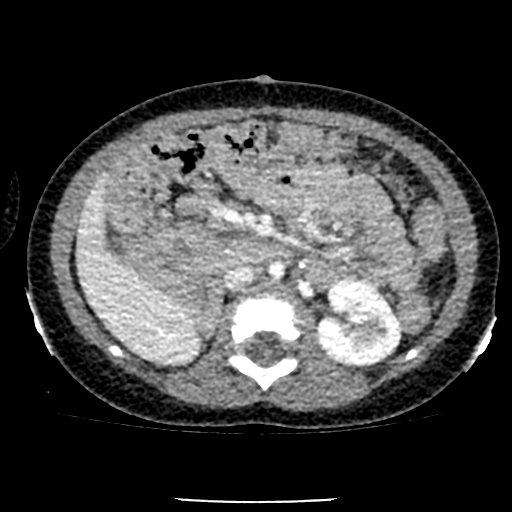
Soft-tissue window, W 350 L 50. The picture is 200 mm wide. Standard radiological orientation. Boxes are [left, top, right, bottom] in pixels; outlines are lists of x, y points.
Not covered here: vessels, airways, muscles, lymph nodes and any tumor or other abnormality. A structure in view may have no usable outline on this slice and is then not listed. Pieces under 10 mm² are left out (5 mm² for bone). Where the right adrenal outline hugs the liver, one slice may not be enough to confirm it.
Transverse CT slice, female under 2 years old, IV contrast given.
Anatomy:
The spinal canal is at outline 260,331 266,331 276,334 280,336 283,340 283,355 280,360 273,365 265,367 259,365 252,360 247,354 247,345 250,338 255,333. Liver: outline 103,176 105,244 127,267 186,311 200,341 198,355 188,363 158,363 126,347 101,322 84,293 76,270 76,238 86,201 97,180; 14.9 cm². Stomach: [381, 174, 413, 205]. The duodenum is at outline 185,223 197,224 221,237 249,238 281,244 293,250 295,255 247,263 229,269 212,267 199,260 188,249 181,232 181,227; 4.4 cm². Small intestine at outline 197,176 221,185 219,197 208,203 205,212 200,217 184,221 179,228 185,249 202,264 223,273 221,313 216,330 205,346 189,311 126,263 107,243 110,235 150,237 172,224 176,220 174,209 158,201 156,194 171,190 177,197 190,189 191,181; outline 340,162 359,166 383,187 394,212 403,221 406,239 424,266 418,283 398,297 359,277 335,281 323,291 316,290 298,268 297,262 309,255 327,260 336,260 342,255 290,233 278,213 252,202 262,177 275,166; 33.2 cm². Large intestine at outline 253,118 349,130 358,137 358,153 353,158 336,161 278,163 263,173 248,200 237,196 207,168 194,176 186,187 173,182 166,189 155,192 155,200 174,217 169,224 150,235 124,235 112,229 106,215 107,183 116,166 129,153 162,134 191,128 206,129; outline 413,291 421,291 426,293 432,305 432,316 428,325 423,332 416,336 409,335 403,329 396,312 397,306 402,297 405,294; outline 425,196 430,196 440,203 447,222 447,250 443,259 437,263 429,263 418,254 410,229 410,214 412,209; 26.8 cm². Left kidney: outline 347,280 363,281 375,288 390,307 400,330 399,341 394,350 367,365 346,365 332,359 323,351 318,339 322,319 332,315 327,291 333,285; 8.2 cm². The bones are at [112, 347, 119, 354]; outline 234,356 243,356 262,368 269,368 283,360 293,360 295,362 295,365 288,373 278,377 268,386 262,387 252,377 243,373 232,363 231,359; outline 267,297 285,302 291,307 297,336 293,339 286,339 273,330 264,329 254,332 241,341 236,341 232,334 232,328 238,307 246,300. Skin surface: outline 247,77 272,77 332,86 389,104 420,122 448,145 483,190 499,242 492,331 476,360 423,405 368,427 333,432 303,432 264,426 187,427 155,423 123,413 90,393 53,356 38,332 27,296 24,246 16,232 1,234 1,215 27,207 65,157 90,133 119,113 179,88.